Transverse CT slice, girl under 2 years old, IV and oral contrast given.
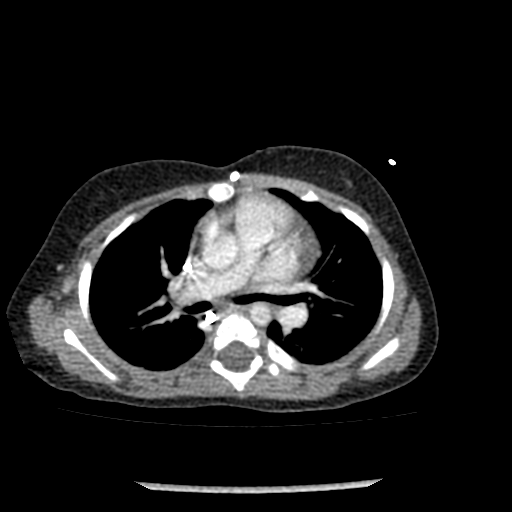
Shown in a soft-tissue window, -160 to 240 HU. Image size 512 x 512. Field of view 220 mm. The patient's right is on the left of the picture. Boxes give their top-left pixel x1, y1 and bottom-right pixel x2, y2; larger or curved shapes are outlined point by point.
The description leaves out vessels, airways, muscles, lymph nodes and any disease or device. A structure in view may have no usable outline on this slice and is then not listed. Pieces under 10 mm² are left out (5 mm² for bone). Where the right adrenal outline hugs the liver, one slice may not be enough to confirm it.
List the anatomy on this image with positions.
The vertebral canal is at x1=221 y1=340 x2=253 y2=371. The right lung is at outline [174, 200, 206, 200, 210, 206, 195, 220, 185, 257, 177, 272, 171, 271, 164, 248, 159, 247, 159, 271, 166, 281, 165, 289, 137, 314, 167, 305, 169, 310, 164, 315, 142, 327, 172, 323, 188, 316, 195, 321, 203, 339, 194, 353, 175, 366, 152, 369, 121, 356, 100, 334, 90, 308, 90, 286, 94, 270, 107, 247, 153, 210]. The left lung is at outline [283, 193, 303, 202, 319, 203, 354, 224, 367, 238, 380, 267, 381, 303, 373, 325, 351, 349, 330, 361, 302, 361, 287, 352, 267, 332, 272, 323, 276, 323, 284, 335, 303, 327, 310, 317, 312, 305, 300, 300, 299, 296, 318, 292, 311, 273, 322, 254, 320, 242, 309, 222, 281, 195]. Esophagus at x1=198 y1=307 x2=224 y2=329. Left nipple area at x1=332 y1=165 x2=357 y2=192. The bone is at outline [66, 329, 70, 329, 74, 333, 86, 351, 109, 372, 113, 374, 115, 377, 114, 379, 108, 377, 82, 351, 65, 340, 64, 331]; x1=78 y1=263 x2=90 y2=317; outline [130, 216, 132, 216, 133, 219, 129, 224, 105, 244, 106, 239, 110, 233]; x1=209 y1=184 x2=233 y2=201; outline [256, 356, 259, 356, 261, 358, 262, 363, 243, 385, 243, 388, 240, 390, 237, 389, 227, 378, 215, 371, 210, 365, 214, 360, 216, 360, 221, 364, 224, 369, 235, 373, 242, 373, 250, 369, 250, 365]; x1=214 y1=314 x2=259 y2=349; x1=268 y1=342 x2=292 y2=369; x1=269 y1=364 x2=278 y2=375; x1=302 y1=191 x2=317 y2=200; x1=341 y1=208 x2=368 y2=232; outline [394, 339, 397, 339, 398, 344, 397, 347, 389, 355, 381, 359, 371, 367, 364, 367, 376, 353]; x1=380 y1=261 x2=393 y2=324. The body surface (skin) is at outline [284, 145, 322, 148, 351, 158, 378, 180, 395, 204, 425, 272, 437, 315, 435, 349, 417, 376, 388, 393, 338, 409, 265, 413, 230, 407, 151, 409, 97, 401, 58, 389, 29, 368, 14, 338, 9, 303, 57, 215, 86, 181, 104, 170, 131, 162, 174, 159, 223, 164, 264, 148].